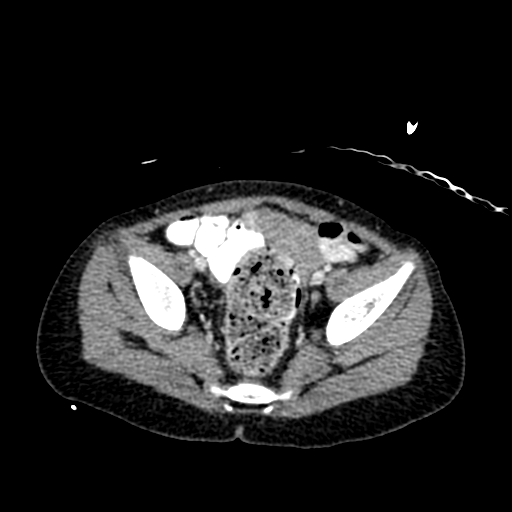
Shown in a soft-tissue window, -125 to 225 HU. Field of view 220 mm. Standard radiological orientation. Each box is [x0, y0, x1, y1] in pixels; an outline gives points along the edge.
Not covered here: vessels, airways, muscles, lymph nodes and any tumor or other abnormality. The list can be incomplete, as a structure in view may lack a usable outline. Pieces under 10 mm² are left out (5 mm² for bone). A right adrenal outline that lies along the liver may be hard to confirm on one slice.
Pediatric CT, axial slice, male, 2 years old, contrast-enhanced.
On this slice:
| Structure | Location |
|---|---|
| Large bowel | [163, 212, 199, 247] |
| Small bowel | outline 262,205 273,206 309,222 324,219 341,221 366,240 368,249 352,263 326,262 313,270 303,285 299,265 289,253 274,245 259,244 244,252 226,282 220,283 194,245 201,217 240,212 |
| Rectum | outline 264,245 286,253 296,263 301,305 289,324 289,344 285,353 269,373 255,378 237,372 228,363 224,314 226,288 234,268 247,251 |
| Bone | outline 131,256 140,257 152,264 165,274 181,292 185,312 182,324 178,329 169,330 158,325 146,312 131,272 129,264; outline 240,384 254,384 262,386 278,396 287,392 290,393 287,398 277,398 268,402 257,403 232,399 222,393 217,394 211,389 214,386 226,391 231,387; outline 407,262 413,266 410,273 380,315 350,340 338,345 330,343 327,338 326,328 336,307 347,298 392,276 |
| Body surface (skin) | outline 235,179 282,180 326,190 372,212 425,247 438,268 464,343 463,380 455,396 445,406 378,437 321,448 294,448 165,437 72,401 48,383 40,369 36,351 40,316 60,270 86,236 107,219 127,210 195,186 |